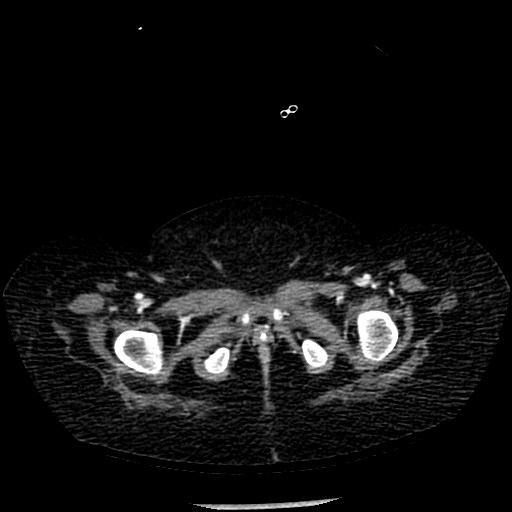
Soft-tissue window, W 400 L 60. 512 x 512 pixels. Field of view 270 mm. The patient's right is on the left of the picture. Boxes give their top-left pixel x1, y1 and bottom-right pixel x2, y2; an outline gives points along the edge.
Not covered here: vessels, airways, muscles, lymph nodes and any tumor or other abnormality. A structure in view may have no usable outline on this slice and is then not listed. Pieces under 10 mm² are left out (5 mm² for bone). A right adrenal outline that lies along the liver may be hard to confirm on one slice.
Transverse CT slice, 2 y, boy, IV contrast given.
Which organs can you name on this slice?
Upper right femur and upper left femur.
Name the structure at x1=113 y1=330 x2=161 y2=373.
Upper right femur.
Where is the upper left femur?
At x1=356 y1=310 x2=398 y2=361.
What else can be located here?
Remaining bones: x1=205 y1=348 x2=229 y2=373; x1=272 y1=308 x2=284 y2=318; x1=302 y1=340 x2=327 y2=366
Body surface (skin): outline [256, 194, 296, 197, 326, 208, 354, 224, 366, 244, 374, 240, 379, 230, 388, 226, 431, 223, 459, 230, 482, 245, 508, 279, 510, 298, 489, 359, 465, 402, 440, 424, 395, 441, 330, 459, 267, 466, 214, 466, 162, 461, 99, 447, 78, 438, 40, 393, 16, 344, 2, 296, 15, 269, 40, 246, 73, 234, 112, 235, 146, 252, 154, 232, 177, 215, 215, 200]